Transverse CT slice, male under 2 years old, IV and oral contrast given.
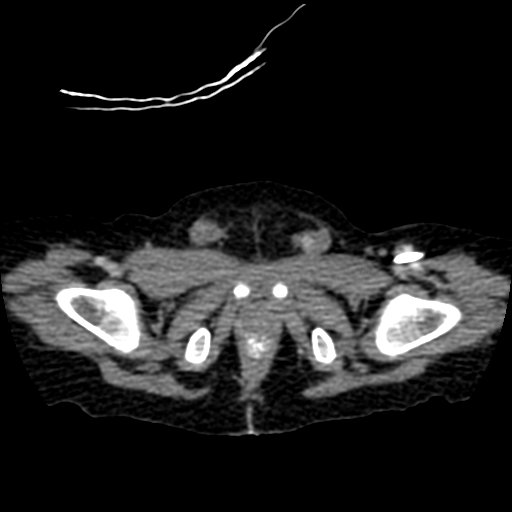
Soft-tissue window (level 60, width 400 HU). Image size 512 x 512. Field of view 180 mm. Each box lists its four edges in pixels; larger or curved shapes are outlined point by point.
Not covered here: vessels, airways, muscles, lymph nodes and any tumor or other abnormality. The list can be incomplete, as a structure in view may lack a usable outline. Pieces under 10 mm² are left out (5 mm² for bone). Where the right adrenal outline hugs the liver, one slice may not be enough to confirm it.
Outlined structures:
Rectum: left=241, top=329, right=271, bottom=361. Prostate at left=246, top=305, right=273, bottom=327. Right proximal femur: outline (67, 288) (98, 291) (116, 289) (129, 296) (135, 306) (139, 332) (137, 345) (131, 351) (123, 351) (71, 317) (56, 299) (58, 293); about 4.3 cm² on this slice. Left proximal femur: outline (401, 294) (448, 304) (456, 308) (460, 315) (451, 326) (438, 335) (396, 354) (387, 354) (381, 351) (376, 344) (376, 329) (386, 306); about 4.2 cm² on this slice. Other bones at left=185, top=328, right=209, bottom=363; left=234, top=284, right=249, bottom=297; left=273, top=283, right=287, bottom=297; left=312, top=328, right=335, bottom=363. Outer skin contour at outline (256, 180) (271, 180) (315, 192) (336, 205) (354, 224) (370, 232) (414, 222) (437, 222) (510, 240) (511, 270) (501, 326) (487, 364) (468, 397) (457, 402) (434, 397) (400, 411) (379, 411) (364, 417) (314, 423) (286, 433) (240, 436) (203, 435) (129, 417) (93, 417) (72, 403) (48, 403) (26, 368) (8, 319) (0, 270) (4, 225) (19, 218) (52, 214) (87, 214) (100, 220) (111, 220) (127, 213) (155, 216) (193, 192).